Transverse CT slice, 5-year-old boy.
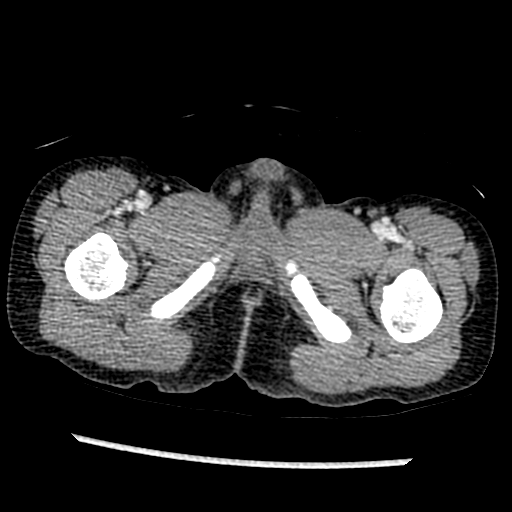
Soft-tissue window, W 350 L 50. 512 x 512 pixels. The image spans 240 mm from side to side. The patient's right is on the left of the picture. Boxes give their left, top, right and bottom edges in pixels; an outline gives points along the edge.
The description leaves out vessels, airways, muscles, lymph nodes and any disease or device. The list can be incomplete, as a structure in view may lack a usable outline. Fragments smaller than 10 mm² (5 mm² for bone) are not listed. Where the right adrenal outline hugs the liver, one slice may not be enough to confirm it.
Anatomy:
[{"structure": "upper right femur", "location": ["outline (98, 233) (109, 236) (115, 242) (118, 255) (124, 261) (126, 268) (121, 285) (111, 295) (100, 299) (87, 297) (76, 291) (65, 270) (65, 264) (70, 254)"]},
{"structure": "upper left femur", "location": ["outline (409, 269) (419, 270) (436, 293) (441, 303) (441, 316) (437, 324) (425, 336) (416, 341) (402, 342) (394, 338) (386, 328) (381, 306) (384, 288) (388, 287) (402, 272)"]},
{"structure": "remaining bones", "location": ["outline (213, 258) (218, 259) (217, 261) (212, 262) (215, 268) (211, 278) (179, 310) (169, 317) (163, 318) (155, 317) (151, 314) (152, 306) (157, 301) (178, 288) (201, 265) (206, 262) (211, 262)", "left=286, top=263, right=295, bottom=273", "outline (298, 274) (301, 274) (306, 278) (318, 301) (344, 322) (350, 331) (348, 339) (343, 342) (332, 342) (326, 339) (318, 330) (312, 318) (292, 290) (291, 281) (294, 276)"]},
{"structure": "body surface (skin)", "location": ["outline (87, 156) (134, 158) (156, 170) (199, 185) (211, 181) (232, 166) (265, 158) (297, 170) (335, 200) (357, 197) (386, 199) (417, 194) (464, 208) (486, 231) (497, 266) (495, 338) (485, 367) (469, 386) (434, 399) (416, 403) (375, 401) (352, 407) (328, 408) (269, 397) (235, 380) (181, 394) (149, 386) (113, 387) (87, 379) (33, 353) (16, 337) (5, 307) (5, 284) (14, 231) (22, 208) (38, 181) (55, 167)"]}]